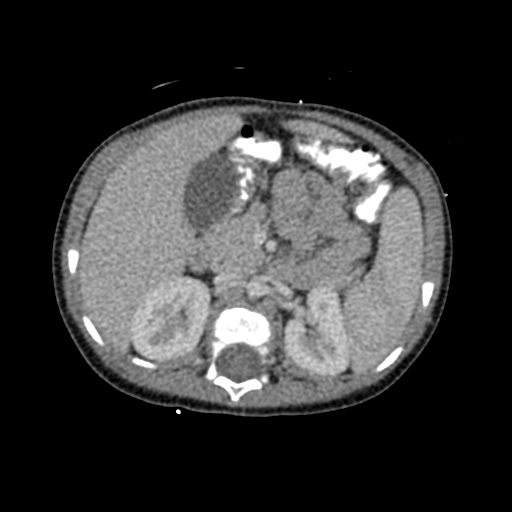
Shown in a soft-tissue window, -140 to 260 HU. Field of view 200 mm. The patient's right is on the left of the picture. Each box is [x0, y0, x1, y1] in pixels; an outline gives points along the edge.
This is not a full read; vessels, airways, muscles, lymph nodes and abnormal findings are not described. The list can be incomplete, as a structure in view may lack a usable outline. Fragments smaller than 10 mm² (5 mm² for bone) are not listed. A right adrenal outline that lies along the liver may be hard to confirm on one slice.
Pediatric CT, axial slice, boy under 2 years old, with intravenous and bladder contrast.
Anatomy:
Liver: outline 226,114 240,116 238,128 219,148 194,160 179,189 179,216 195,232 183,271 157,280 140,297 129,320 129,346 121,354 98,331 80,289 82,238 102,185 129,153 164,130 188,120; outline 280,119 305,119 325,124 327,126 344,132 350,136 354,141 352,143 342,143 297,133 295,131 291,131 283,127 278,122; area 28.3 cm²
Right kidney: outline 178,276 198,278 209,288 211,301 207,320 197,344 190,351 167,361 152,361 134,348 130,329 132,319 140,301 151,288 162,280; area 8.1 cm²
Gallbladder: outline 209,155 220,156 232,166 238,179 237,195 229,211 216,224 205,229 194,229 182,215 182,190 192,166 200,158; area 5.0 cm²
Duodenum: [188, 236, 209, 275]; [261, 254, 296, 282]; area 2.2 cm²
Pancreas: outline 255,201 261,201 267,207 267,213 259,228 253,234 253,242 263,252 261,265 254,273 213,271 210,268 211,259 206,234 213,228 245,213; area 4.5 cm²
Vertebral canal: [220, 344, 259, 380]
Large bowel: outline 245,120 259,130 278,138 282,143 283,156 281,166 278,169 263,169 261,171 260,184 256,193 241,213 229,217 228,214 238,198 240,179 235,167 226,155 226,144; outline 295,134 346,145 367,142 381,153 390,167 394,186 386,196 376,225 370,225 354,216 352,194 344,183 333,181 289,151 289,141; area 11.7 cm²
Small bowel: outline 296,164 307,166 330,182 344,187 349,199 349,213 372,230 373,244 367,270 341,293 325,286 314,286 305,291 291,286 298,266 271,225 270,184 280,169; area 14.2 cm²
Left kidney: outline 317,287 328,288 338,295 345,326 349,363 345,370 335,375 322,376 311,373 292,362 284,351 283,335 287,320 303,314 309,292; area 6.7 cm²
Spleen: outline 403,184 413,190 422,218 424,261 419,295 410,320 389,351 370,369 357,374 351,366 343,296 372,267 378,252 386,199 391,191; area 13.9 cm²
Bone: [68, 249, 78, 272]; [83, 317, 102, 343]; [135, 360, 153, 367]; outline 212,364 215,368 217,377 223,376 236,384 245,382 247,380 256,379 261,384 261,387 258,389 250,389 246,391 235,401 232,399 229,392 225,388 214,383 212,379 209,379 207,377 208,370; [213, 307, 271, 356]; [377, 348, 401, 370]; [422, 282, 433, 306]
Body surface (skin): outline 220,96 317,103 363,115 404,138 434,170 446,200 452,238 446,299 438,323 423,350 409,368 379,394 345,408 285,416 240,416 172,408 137,399 106,382 87,363 68,332 52,280 53,241 63,200 78,169 89,154 118,129 170,105